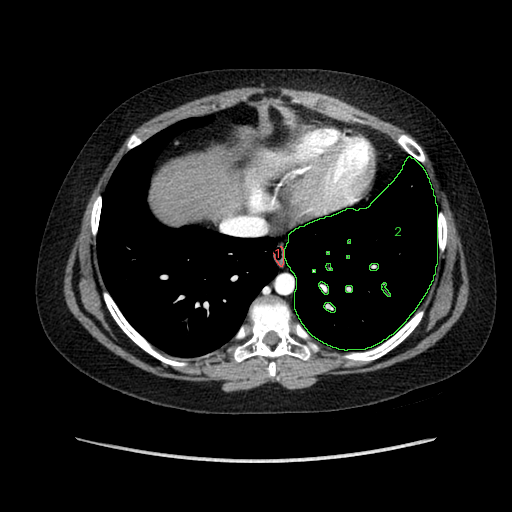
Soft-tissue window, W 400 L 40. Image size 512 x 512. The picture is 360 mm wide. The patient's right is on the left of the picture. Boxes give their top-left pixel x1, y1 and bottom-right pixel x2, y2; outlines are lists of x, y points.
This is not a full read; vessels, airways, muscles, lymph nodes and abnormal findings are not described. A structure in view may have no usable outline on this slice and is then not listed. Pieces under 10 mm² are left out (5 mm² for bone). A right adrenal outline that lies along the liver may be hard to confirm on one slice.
CT, axial slice, male aged 13, with intravenous and oral contrast.
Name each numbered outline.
1: esophagus
2: left lung
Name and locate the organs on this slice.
- Spinal canal: x1=262 y1=330 x2=282 y2=347
- Right lung: outline [206, 116, 211, 118, 208, 123, 184, 129, 172, 137, 153, 160, 145, 193, 147, 209, 159, 224, 172, 230, 194, 226, 234, 238, 274, 238, 277, 242, 271, 256, 277, 272, 251, 301, 241, 324, 227, 341, 201, 355, 181, 357, 148, 340, 126, 318, 111, 295, 98, 263, 98, 228, 104, 193, 120, 161, 132, 149, 177, 122] with a hole [161, 273, 170, 277, 161, 280, 158, 277] with a hole [235, 273, 239, 277, 231, 282, 229, 278] with a hole [181, 293, 186, 297, 173, 304, 172, 302] with a hole [205, 299, 210, 303, 207, 318, 204, 310, 193, 307, 197, 300] with a hole [186, 317, 190, 328, 189, 332, 185, 328, 185, 323, 181, 321]
- Left lung: outline [408, 156, 425, 170, 437, 205, 437, 264, 433, 280, 415, 310, 386, 339, 365, 349, 344, 350, 327, 345, 307, 331, 294, 309, 296, 278, 284, 258, 288, 234, 299, 226, 346, 208, 357, 210, 367, 207, 394, 179] with a hole [321, 281, 328, 287, 326, 294, 318, 285] with a hole [326, 302, 335, 308, 333, 312, 323, 306]
- Heart: outline [323, 126, 362, 135, 372, 144, 375, 171, 370, 189, 345, 207, 293, 223, 276, 221, 249, 209, 246, 204, 250, 165, 262, 154]
- Esophagus: x1=273 y1=246 x2=283 y2=266
- Liver: outline [236, 140, 245, 141, 258, 152, 245, 169, 243, 208, 229, 217, 181, 227, 160, 222, 152, 213, 147, 198, 155, 172, 183, 154, 232, 144]
- Skeleton: x1=91 y1=197 x2=101 y2=233; outline [105, 294, 111, 298, 125, 320, 143, 338, 153, 351, 166, 359, 175, 362, 180, 362, 183, 364, 172, 365, 166, 363, 138, 345, 121, 328, 113, 317, 107, 306, 104, 297]; x1=128 y1=136 x2=140 y2=147; outline [277, 305, 284, 306, 288, 312, 288, 335, 295, 342, 305, 346, 309, 351, 309, 356, 306, 359, 301, 359, 290, 354, 268, 354, 261, 356, 251, 355, 240, 361, 236, 360, 234, 356, 236, 349, 248, 342, 254, 335, 254, 309, 259, 306, 274, 307] with a hole [271, 329, 276, 331, 282, 339, 273, 353, 262, 343, 264, 334]; x1=238 y1=328 x2=244 y2=337; x1=268 y1=362 x2=275 y2=375; x1=296 y1=326 x2=305 y2=336; outline [419, 313, 421, 313, 421, 318, 416, 326, 398, 344, 382, 355, 370, 360, 355, 360, 348, 357, 353, 354, 368, 352, 379, 347, 393, 337]; outline [401, 136, 409, 138, 420, 148, 424, 156, 423, 160, 416, 158, 405, 149, 398, 141]; x1=438 y1=214 x2=446 y2=249
- Outer skin contour: outline [230, 68, 317, 68, 374, 78, 412, 95, 443, 124, 477, 186, 487, 217, 495, 267, 493, 324, 484, 346, 465, 368, 447, 379, 395, 399, 354, 409, 323, 413, 210, 414, 156, 405, 109, 388, 78, 370, 54, 347, 38, 315, 36, 269, 52, 205, 80, 150, 99, 124, 137, 93, 179, 76]